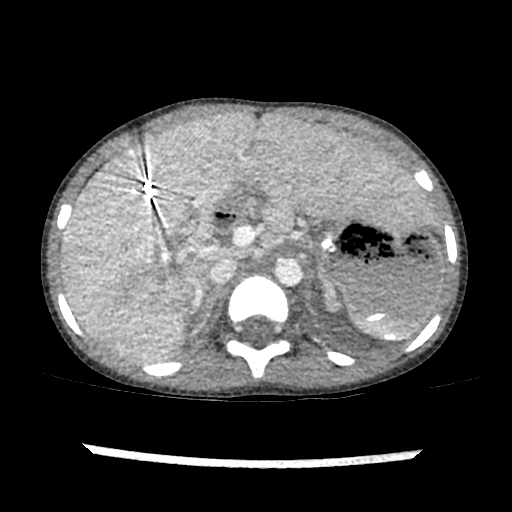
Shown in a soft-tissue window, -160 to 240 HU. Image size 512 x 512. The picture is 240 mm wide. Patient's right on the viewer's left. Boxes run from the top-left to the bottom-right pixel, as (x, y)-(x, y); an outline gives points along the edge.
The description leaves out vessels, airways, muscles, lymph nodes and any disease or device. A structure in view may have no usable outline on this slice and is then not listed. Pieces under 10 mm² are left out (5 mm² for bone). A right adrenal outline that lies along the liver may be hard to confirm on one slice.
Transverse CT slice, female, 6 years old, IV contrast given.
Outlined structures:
| Label | Position |
|---|---|
| Spinal canal | (242, 315)-(274, 346) |
| Liver | outline (234, 111) (250, 111) (258, 119) (266, 112) (284, 113) (310, 121) (327, 122) (372, 137) (411, 173) (439, 223) (424, 223) (404, 230) (357, 215) (347, 215) (335, 221) (297, 216) (291, 231) (276, 233) (265, 224) (263, 205) (257, 197) (250, 194) (226, 195) (209, 210) (213, 238) (227, 246) (255, 245) (262, 251) (261, 258) (220, 258) (212, 264) (211, 286) (185, 325) (185, 345) (180, 356) (145, 365) (126, 361) (103, 348) (84, 330) (64, 290) (59, 265) (60, 245) (78, 196) (91, 176) (126, 148) (183, 122) |
| Stomach | outline (348, 218) (366, 220) (400, 232) (430, 225) (443, 236) (444, 282) (441, 293) (428, 317) (406, 338) (377, 339) (358, 328) (338, 286) (320, 265) (317, 250) (322, 234) (330, 226) |
| Duodenum | (212, 208)-(240, 235) |
| Right adrenal gland | outline (217, 283) (223, 285) (215, 300) (207, 322) (198, 333) (193, 336) (188, 335) (188, 330) (191, 323) (202, 307) (206, 298) |
| Left adrenal gland | outline (317, 272) (321, 273) (330, 281) (334, 289) (335, 296) (341, 305) (341, 308) (338, 311) (332, 312) (327, 309) (325, 303) (324, 289) (319, 280) |
| Bones | (58, 205)-(71, 226); (58, 296)-(79, 331); (145, 362)-(179, 375); outline (233, 340) (256, 350) (263, 349) (271, 344) (275, 344) (282, 341) (287, 343) (288, 348) (283, 353) (280, 353) (270, 358) (266, 363) (262, 373) (257, 377) (252, 373) (250, 366) (243, 357) (232, 353) (228, 349) (229, 342); (230, 276)-(287, 321); (329, 352)-(351, 365); (409, 317)-(439, 349); (416, 171)-(431, 189); (445, 228)-(456, 260) |
| Skin surface | outline (198, 98) (315, 102) (351, 108) (391, 124) (428, 157) (455, 200) (467, 247) (467, 279) (459, 312) (447, 336) (429, 357) (401, 375) (350, 391) (312, 397) (261, 395) (204, 400) (164, 396) (116, 382) (93, 370) (74, 353) (54, 323) (42, 286) (42, 235) (52, 199) (74, 164) (104, 136) (150, 111) |